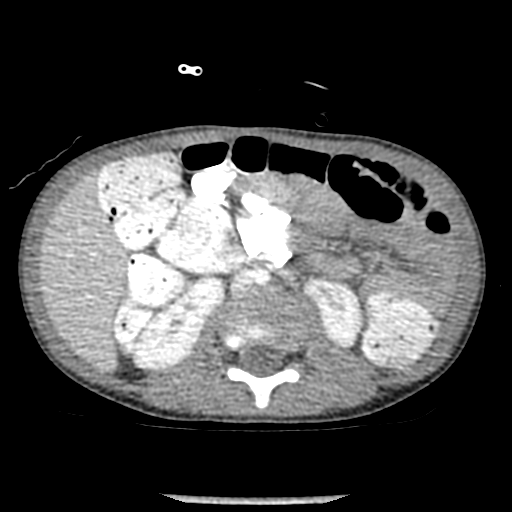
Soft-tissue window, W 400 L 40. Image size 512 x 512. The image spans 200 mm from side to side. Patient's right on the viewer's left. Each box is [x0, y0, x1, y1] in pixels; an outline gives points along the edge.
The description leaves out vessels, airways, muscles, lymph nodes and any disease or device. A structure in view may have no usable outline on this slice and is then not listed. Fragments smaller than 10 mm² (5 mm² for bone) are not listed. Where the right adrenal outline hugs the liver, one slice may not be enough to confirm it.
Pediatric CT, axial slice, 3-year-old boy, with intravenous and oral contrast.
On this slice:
[{"structure": "liver", "location": ["outline 93,168 95,203 119,244 127,267 125,289 111,321 117,366 107,373 82,361 59,338 46,311 39,276 44,226 66,193"]},
{"structure": "large bowel", "location": ["outline 161,150 173,150 177,155 182,169 182,185 191,197 219,207 230,217 245,254 245,264 232,273 193,275 179,295 146,320 128,358 121,352 114,332 114,317 128,284 128,257 96,199 96,174 99,166 108,160", "outline 381,291 403,294 440,320 441,326 431,347 411,365 400,368 381,367 368,362 360,351 360,338 367,322 365,300 368,295"]},
{"structure": "right kidney", "location": ["outline 203,277 218,280 223,286 224,296 206,321 189,354 178,363 164,369 138,366 133,358 134,347 147,323 175,301 192,283"]},
{"structure": "small bowel", "location": ["outline 242,133 259,133 315,148 363,152 398,162 417,175 449,212 462,248 461,280 446,317 443,319 413,296 397,289 370,291 361,302 357,293 339,279 309,275 294,267 269,269 252,262 230,213 218,203 205,201 187,191 178,153 188,144"]},
{"structure": "vertebral canal", "location": ["[240, 343, 281, 376]"]},
{"structure": "left kidney", "location": ["outline 314,279 328,279 338,282 346,286 355,296 361,310 362,326 359,335 351,345 339,346 332,342 325,334 318,306 305,288 305,284"]},
{"structure": "bone", "location": ["[226, 335, 243, 347]", "outline 230,368 240,369 257,378 272,376 286,369 295,370 299,376 297,380 294,382 284,381 275,385 269,392 267,404 261,408 256,405 255,394 246,382 241,380 232,380 228,376 227,372"]},
{"structure": "body surface (skin)", "location": ["outline 197,123 284,126 301,128 305,132 374,138 415,152 440,168 460,190 471,210 485,259 485,282 477,317 464,347 452,364 429,385 386,409 356,419 303,425 238,425 159,419 110,401 62,372 37,342 19,288 19,244 36,195 60,165 80,152 137,134 193,127"]}]